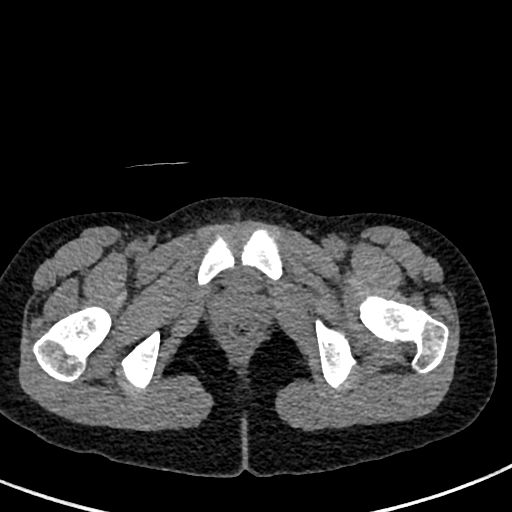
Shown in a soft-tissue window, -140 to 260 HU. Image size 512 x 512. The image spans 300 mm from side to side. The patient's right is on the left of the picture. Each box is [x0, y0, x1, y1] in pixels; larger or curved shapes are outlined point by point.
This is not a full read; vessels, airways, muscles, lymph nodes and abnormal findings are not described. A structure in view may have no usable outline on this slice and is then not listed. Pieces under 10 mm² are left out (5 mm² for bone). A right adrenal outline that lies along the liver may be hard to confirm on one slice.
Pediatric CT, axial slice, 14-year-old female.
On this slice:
Upper right femur: outline 93,306 101,307 109,313 111,318 109,331 87,356 86,368 76,380 68,382 52,377 37,362 32,350 33,344 62,318
Bladder: outline 243,266 253,267 260,271 263,280 262,287 260,289 256,291 236,291 228,290 221,285 220,275 224,270
Rectum: outline 238,314 245,314 252,317 257,324 257,334 255,340 250,349 244,354 239,354 230,347 226,340 224,332 227,321 231,317
Upper left femur: outline 370,296 385,298 415,308 448,328 445,351 434,368 420,372 411,365 417,351 416,344 412,340 383,339 365,327 360,319 358,307 365,298
Remaining bones: outline 156,331 159,333 159,345 152,376 144,387 137,387 126,377 122,361 138,345; outline 219,237 225,242 226,247 233,257 233,265 221,269 206,283 200,284 198,282 198,272 200,266 209,248 214,244; outline 257,230 264,230 272,238 276,246 277,254 281,263 281,275 277,279 273,279 254,265 244,264 242,262 242,253 244,250 244,246 253,233; outline 317,320 329,330 337,332 343,336 347,341 351,356 355,361 345,379 337,387 333,387 328,383 322,371 316,334
Body surface (skin): outline 225,196 263,198 322,215 395,214 419,220 444,235 474,270 493,319 496,378 491,395 478,416 461,431 413,451 322,473 273,477 249,474 198,477 123,465 56,447 1,416 0,275 33,233 68,216 122,212 159,218 193,202